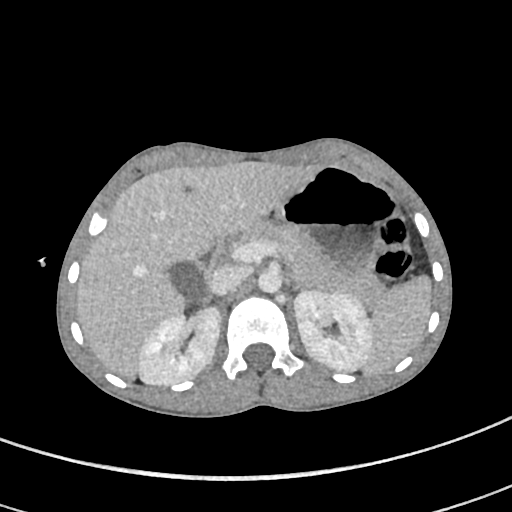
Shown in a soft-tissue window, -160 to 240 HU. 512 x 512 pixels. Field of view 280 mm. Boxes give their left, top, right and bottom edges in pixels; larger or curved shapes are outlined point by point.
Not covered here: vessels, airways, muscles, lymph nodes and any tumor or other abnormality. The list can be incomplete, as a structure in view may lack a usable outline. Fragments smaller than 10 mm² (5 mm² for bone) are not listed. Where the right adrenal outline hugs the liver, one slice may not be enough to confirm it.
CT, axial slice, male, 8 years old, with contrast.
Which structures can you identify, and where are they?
- Liver: outline (248, 161) (321, 166) (279, 200) (265, 216) (211, 240) (188, 259) (175, 259) (167, 264) (167, 280) (185, 305) (180, 312) (160, 319) (147, 331) (137, 353) (136, 378) (133, 381) (123, 379) (91, 349) (76, 314) (76, 291) (84, 258) (107, 226) (116, 198) (134, 182) (159, 170)
- Right kidney: outline (209, 306) (218, 309) (220, 328) (214, 355) (206, 367) (196, 376) (172, 385) (144, 383) (139, 376) (139, 353) (151, 329) (167, 318) (178, 315) (188, 318) (194, 312)
- Gallbladder: outline (181, 260) (186, 260) (193, 263) (205, 279) (208, 295) (204, 301) (199, 303) (190, 303) (186, 301) (177, 293) (171, 284) (167, 271) (168, 266) (174, 262)
- Duodenum: outline (219, 238) (223, 238) (223, 243) (217, 260) (213, 267) (211, 277) (208, 281) (203, 272) (191, 258) (205, 246)
- Pancreas: outline (263, 221) (279, 223) (295, 233) (328, 266) (341, 274) (347, 276) (372, 274) (383, 285) (384, 293) (368, 311) (352, 293) (300, 288) (293, 279) (287, 253) (280, 246) (268, 241) (248, 241) (232, 254) (232, 263) (218, 263) (228, 237)
- Spinal canal: outline (254, 343) (266, 343) (270, 345) (273, 350) (273, 359) (269, 364) (264, 367) (251, 367) (244, 360) (243, 354) (245, 349) (249, 345)
- Stomach: outline (328, 165) (345, 168) (375, 182) (390, 192) (397, 202) (395, 214) (377, 224) (373, 257) (362, 274) (347, 274) (330, 265) (274, 214) (280, 201)
- Left kidney: outline (305, 290) (351, 294) (363, 306) (371, 324) (372, 346) (359, 369) (348, 373) (334, 371) (308, 354) (302, 344) (294, 314) (294, 299)
- Spleen: outline (424, 273) (431, 279) (431, 303) (419, 341) (410, 353) (388, 371) (375, 376) (363, 375) (362, 370) (374, 346) (372, 322) (374, 307) (391, 289)
- Large intestine: outline (397, 215) (403, 216) (407, 224) (409, 230) (409, 246) (414, 257) (414, 263) (406, 277) (400, 281) (392, 282) (377, 276) (372, 271) (372, 264) (379, 244) (379, 225)
- Bones: left=68, top=263, right=79, bottom=281; left=72, top=324, right=81, bottom=342; left=90, top=214, right=105, bottom=234; left=107, top=374, right=124, bottom=387; left=173, top=381, right=191, bottom=391; outline (249, 298) (268, 300) (282, 313) (287, 327) (289, 350) (302, 363) (291, 374) (286, 374) (281, 368) (272, 365) (275, 351) (269, 344) (261, 341) (251, 343) (243, 350) (241, 355) (245, 363) (243, 369) (232, 378) (226, 373) (223, 366) (229, 352) (228, 322) (230, 315) (237, 305); left=334, top=374, right=353, bottom=382; left=396, top=358, right=410, bottom=371; left=415, top=214, right=428, bottom=235; left=428, top=313, right=438, bottom=330; left=433, top=263, right=442, bottom=279
- Skin surface: outline (320, 138) (352, 142) (384, 160) (419, 195) (445, 245) (451, 269) (451, 312) (437, 350) (414, 377) (370, 399) (322, 411) (289, 411) (262, 406) (220, 417) (177, 417) (148, 411) (113, 397) (74, 365) (64, 350) (56, 320) (60, 269) (84, 213) (127, 160) (148, 148) (174, 142) (256, 152)